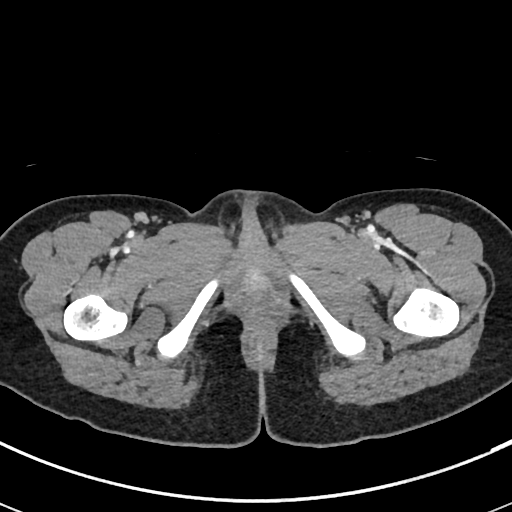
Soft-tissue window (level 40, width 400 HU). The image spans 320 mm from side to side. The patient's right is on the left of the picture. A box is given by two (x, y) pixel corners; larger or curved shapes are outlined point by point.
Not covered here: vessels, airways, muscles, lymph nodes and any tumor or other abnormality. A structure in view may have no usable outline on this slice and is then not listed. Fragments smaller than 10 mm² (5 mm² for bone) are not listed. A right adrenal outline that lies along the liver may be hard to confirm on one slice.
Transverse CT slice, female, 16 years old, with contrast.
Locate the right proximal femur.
Outline (94, 294) (101, 296) (110, 307) (124, 312) (127, 315) (127, 324) (121, 333) (111, 337) (96, 340) (77, 340) (70, 336) (64, 329) (63, 312) (74, 300).
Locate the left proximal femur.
Outline (415, 287) (434, 290) (457, 303) (459, 322) (450, 334) (442, 337) (422, 337) (405, 333) (394, 326) (392, 318) (395, 312).
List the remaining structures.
Other bones: outline (213, 280) (217, 284) (215, 289) (195, 321) (185, 345) (174, 356) (163, 355) (158, 348) (159, 340) (168, 334) (185, 317) (200, 292) (207, 284); outline (291, 275) (297, 276) (304, 282) (334, 319) (364, 339) (365, 344) (361, 351) (353, 355) (347, 355) (337, 350) (320, 319) (293, 284) (290, 277)
Skin surface: outline (399, 188) (455, 192) (479, 203) (511, 229) (511, 383) (451, 417) (392, 437) (339, 447) (301, 447) (261, 435) (238, 447) (188, 448) (99, 431) (50, 413) (0, 385) (0, 235) (24, 214) (46, 202) (83, 194) (133, 194) (195, 209) (223, 192) (246, 189) (274, 192) (306, 208) (320, 210) (349, 196)